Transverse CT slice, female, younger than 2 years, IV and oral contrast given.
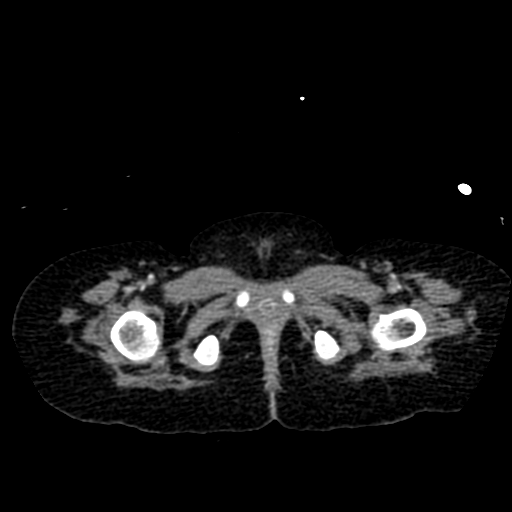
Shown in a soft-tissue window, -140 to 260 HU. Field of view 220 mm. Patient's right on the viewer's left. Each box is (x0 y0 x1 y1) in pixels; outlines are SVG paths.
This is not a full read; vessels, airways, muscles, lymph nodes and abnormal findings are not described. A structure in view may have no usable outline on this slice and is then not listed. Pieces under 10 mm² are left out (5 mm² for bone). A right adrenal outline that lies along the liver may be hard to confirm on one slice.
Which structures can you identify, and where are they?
| Structure | Location |
|---|---|
| Right proximal femur | (110 310 159 360); 3.6 cm² |
| Left proximal femur | (371 309 426 349); 3.2 cm² |
| Other bones | (194 335 218 365); (237 292 248 306); (283 290 293 303); (315 331 338 359) |
| Skin surface | outline M263 211L307 217L346 248L386 238L434 242L470 250L504 270L510 276V303L488 361L466 399L448 411L424 413L378 426L317 433L269 427L227 434L153 433L120 425L89 423L66 415L47 401L24 363L13 329L17 303L37 274L68 254L95 246L147 241L172 249L182 248L217 222Z |